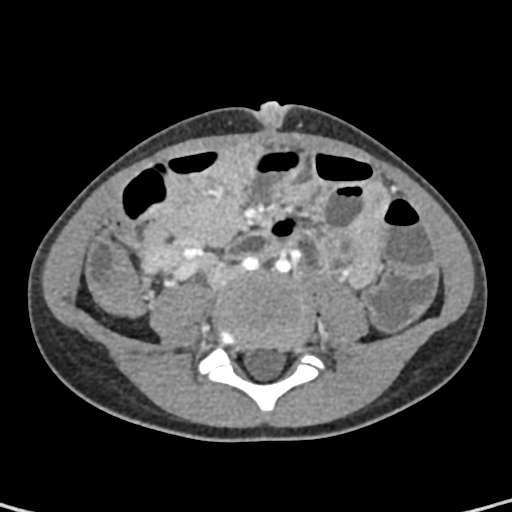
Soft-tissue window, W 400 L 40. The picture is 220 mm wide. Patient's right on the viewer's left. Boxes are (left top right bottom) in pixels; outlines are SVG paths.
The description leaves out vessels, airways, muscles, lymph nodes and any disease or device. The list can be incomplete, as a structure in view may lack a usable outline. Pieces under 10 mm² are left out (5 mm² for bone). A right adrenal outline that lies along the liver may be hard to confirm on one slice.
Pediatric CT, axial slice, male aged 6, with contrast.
On this slice:
| Organ or tissue | Where |
|---|---|
| Small intestine | outline M240 143L269 149L338 152L361 158L375 169L389 193V199L381 212L379 272L374 281L362 288L352 287L347 282L346 270L295 276L293 266L301 253L291 247H283L266 258L248 256L230 260L221 247L186 246L180 251L183 257L194 258L211 253L216 256V263L197 270L183 281L171 275L141 271L134 248L138 240L137 229L125 215L119 201L123 186L136 173L165 158Z |
| Large intestine | outline M114 205L119 207L136 232L134 243L129 244L121 240L119 243L135 270L147 307L138 316L107 312L92 297L86 278L89 246L110 225V211Z; outline M398 196L415 206L427 226L437 263V285L433 300L419 317L398 331L384 332L371 321L360 295L365 288L377 284L386 271L387 263L382 256V217L389 202Z |
| Bones | outline M217 349H221L226 354L233 372L238 377L255 385H271L285 380L296 371L299 365L304 363L302 358L306 355L317 358L323 366L318 367L305 362L306 365L315 368L317 371L316 376L292 386L275 400L270 410H263L244 390L227 383L214 381L209 377L208 372L202 373L200 371L201 362Z; (222 333 232 342) |
| Skin surface | outline M268 103L311 107L355 126L413 168L454 209L478 247L486 277L485 316L473 350L446 383L420 401L359 429L318 439L245 442L191 439L137 425L95 407L57 377L34 338L27 290L32 261L42 239L94 178L150 136L211 110Z |